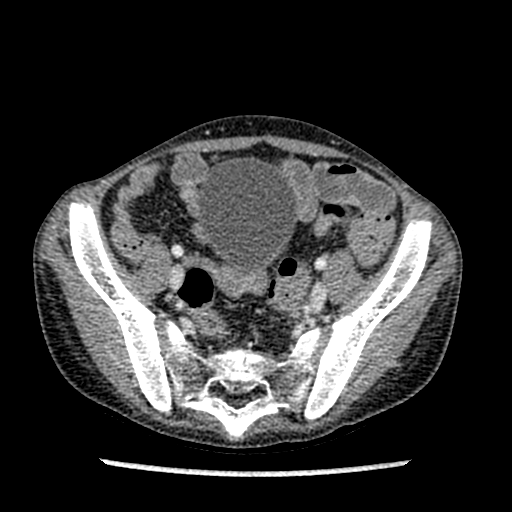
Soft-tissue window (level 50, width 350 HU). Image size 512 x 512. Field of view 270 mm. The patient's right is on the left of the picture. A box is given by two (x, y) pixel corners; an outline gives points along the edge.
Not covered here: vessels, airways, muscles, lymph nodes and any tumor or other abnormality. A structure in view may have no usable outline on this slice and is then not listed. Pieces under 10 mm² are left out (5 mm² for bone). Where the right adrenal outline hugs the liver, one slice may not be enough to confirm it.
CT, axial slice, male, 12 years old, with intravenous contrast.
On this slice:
Small intestine: outline (151, 162) (159, 162) (164, 165) (164, 168) (155, 178) (151, 190) (142, 195) (132, 197) (128, 201) (128, 206) (132, 226) (136, 230) (152, 236) (153, 241) (143, 258) (137, 263) (132, 263) (118, 253) (112, 242) (110, 234) (112, 211) (117, 202) (119, 189) (136, 169); outline (188, 151) (197, 152) (207, 165) (207, 168) (202, 176) (195, 184) (195, 213) (199, 229) (204, 238) (202, 243) (200, 243) (192, 233) (191, 219) (181, 199) (180, 189) (172, 179) (172, 163) (175, 156) (179, 153); outline (188, 255) (205, 258) (219, 266) (226, 267) (243, 274) (254, 274) (264, 270) (267, 274) (269, 282) (267, 290) (262, 296) (259, 296) (251, 291) (247, 291) (238, 298) (231, 297) (217, 286) (214, 275) (207, 266) (201, 263) (184, 265) (182, 263) (182, 258); outline (281, 158) (299, 160) (309, 168) (318, 161) (351, 164) (385, 182) (395, 195) (395, 206) (388, 212) (366, 210) (354, 205) (340, 222) (331, 227) (326, 236) (319, 238) (314, 233) (313, 223) (300, 221) (299, 193) (290, 174) (278, 162)
Large intestine: (177, 266)-(225, 338); (269, 255)-(310, 317); (347, 212)-(394, 266)
Urinary bladder: outline (239, 158) (254, 158) (279, 168) (289, 179) (297, 199) (296, 221) (287, 243) (271, 263) (253, 272) (236, 269) (218, 254) (202, 229) (197, 209) (198, 187) (207, 171)
Bones: outline (72, 203) (84, 207) (89, 205) (93, 210) (103, 248) (116, 275) (155, 316) (153, 324) (170, 391) (170, 405) (166, 411) (154, 407) (142, 391) (115, 314) (76, 264) (69, 231); outline (168, 322) (178, 328) (186, 343) (200, 353) (204, 362) (214, 354) (238, 350) (281, 361) (292, 356) (303, 334) (317, 329) (317, 344) (310, 354) (312, 378) (303, 398) (287, 411) (282, 408) (280, 413) (256, 418) (240, 435) (231, 434) (213, 414) (183, 405) (178, 400) (166, 354) (170, 344) with a hole (214, 379) (225, 384) (231, 392) (245, 391) (260, 383) (267, 394) (255, 396) (244, 408) (235, 410) (221, 400) (207, 396) (207, 386); outline (419, 221) (427, 221) (431, 225) (426, 259) (417, 281) (371, 331) (360, 358) (332, 405) (317, 417) (307, 417) (305, 410) (320, 359) (334, 330) (332, 325) (350, 315) (377, 288) (395, 258) (407, 226)
Skin surface: outline (235, 115) (274, 115) (302, 120) (355, 144) (441, 211) (450, 223) (461, 251) (461, 285) (451, 336) (439, 367) (423, 388) (387, 411) (319, 439) (246, 450) (216, 448) (162, 435) (78, 392) (61, 374) (46, 345) (36, 306) (33, 273) (36, 235) (49, 210) (65, 191) (109, 172) (189, 128)